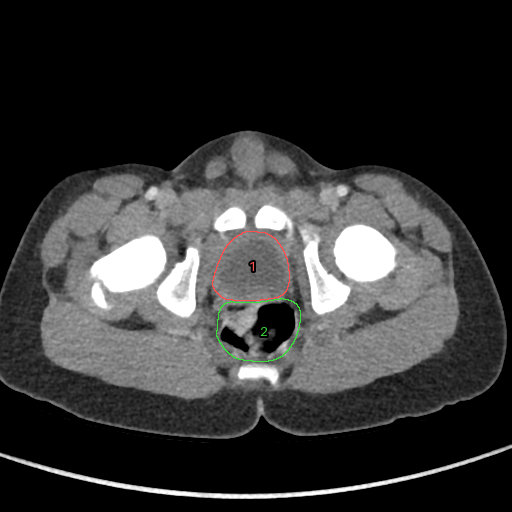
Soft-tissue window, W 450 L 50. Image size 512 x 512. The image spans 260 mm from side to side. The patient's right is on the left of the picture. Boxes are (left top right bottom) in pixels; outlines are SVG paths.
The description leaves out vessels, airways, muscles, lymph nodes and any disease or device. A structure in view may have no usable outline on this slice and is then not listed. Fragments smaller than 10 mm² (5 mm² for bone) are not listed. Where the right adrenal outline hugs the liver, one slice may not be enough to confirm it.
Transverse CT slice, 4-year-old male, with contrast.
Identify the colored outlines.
1: urinary bladder
2: rectum
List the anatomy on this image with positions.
| Label | Position |
|---|---|
| Right femoral head | outline M144 234L156 236L165 250L166 261L161 273L145 287L130 291L108 292L109 308L106 310L100 308L91 294L89 276L91 265L123 244Z; about 9.0 cm² on this slice |
| Urinary bladder | outline M245 231L265 232L274 237L282 247L289 270L288 286L282 295L260 300H232L221 297L214 290L212 280L224 248L234 237Z; about 11.3 cm² on this slice |
| Rectum | outline M280 298L293 301L300 310L296 337L282 356L268 361L243 360L233 357L223 348L216 336V330L218 312L224 303L259 302Z; about 11.5 cm² on this slice |
| Left femoral head | outline M352 224L370 226L388 240L395 248L398 259L403 265L401 276L395 269L381 278L366 282L349 277L337 268L333 260L336 240L342 231Z; about 7.6 cm² on this slice |
| Other bones | (157 247 199 317); (214 207 245 231); (238 366 277 383); (255 205 291 229); outline M303 230L311 240L315 238V235L318 238L317 255L319 262L325 271L349 287V293L342 304L331 311L321 314L314 310L311 303V288L304 260V250L308 243L304 239L302 233Z |
| Outer skin contour | outline M238 130H259L284 138L331 169L365 164L397 168L424 182L449 204L483 256L510 327V345L503 366L484 392L428 415L340 435H292L261 416L256 425L242 436L194 440L98 425L1 385V275L46 193L60 179L83 168L119 163L170 166L211 139Z |